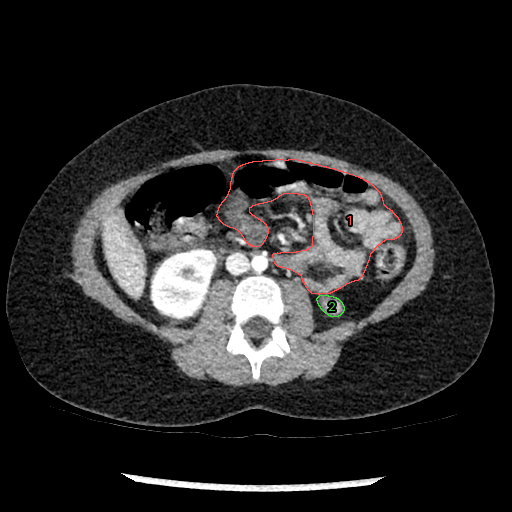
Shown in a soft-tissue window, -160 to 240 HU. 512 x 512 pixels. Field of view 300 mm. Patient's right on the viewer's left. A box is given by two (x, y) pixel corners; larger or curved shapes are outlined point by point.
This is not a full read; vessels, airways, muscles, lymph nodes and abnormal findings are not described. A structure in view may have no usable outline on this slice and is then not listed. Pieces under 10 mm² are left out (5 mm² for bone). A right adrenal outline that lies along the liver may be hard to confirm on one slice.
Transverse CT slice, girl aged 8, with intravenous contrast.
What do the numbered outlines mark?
1: small intestine
2: left kidney
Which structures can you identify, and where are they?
Liver at outline (112, 207) (119, 209) (147, 261) (144, 289) (137, 300) (128, 296) (120, 287) (113, 277) (104, 256) (102, 228) (104, 218). Large intestine at outline (199, 163) (216, 164) (228, 177) (225, 195) (206, 214) (211, 224) (210, 234) (191, 249) (146, 252) (122, 213) (124, 203) (149, 177); (374, 242)-(407, 281). Right kidney: outline (193, 250) (210, 250) (216, 257) (205, 299) (199, 310) (190, 317) (175, 319) (163, 315) (154, 307) (151, 300) (152, 272) (155, 266) (167, 256). Small intestine at outline (291, 158) (334, 168) (368, 181) (380, 192) (383, 203) (398, 217) (402, 226) (398, 237) (386, 239) (374, 249) (358, 280) (330, 293) (311, 293) (299, 274) (277, 266) (273, 261) (273, 253) (305, 250) (312, 245) (313, 215) (305, 195) (284, 193) (249, 208) (268, 228) (267, 236) (259, 246) (248, 244) (236, 229) (223, 224) (216, 216) (230, 188) (232, 173) (238, 166) (252, 161). The left kidney is at (316, 295)-(344, 316). Bones at outline (250, 277) (268, 278) (277, 285) (283, 311) (276, 323) (257, 313) (242, 321) (239, 327) (243, 332) (243, 338) (252, 349) (258, 351) (271, 340) (273, 330) (279, 327) (285, 333) (285, 339) (290, 348) (288, 352) (284, 351) (281, 357) (271, 355) (265, 358) (260, 365) (257, 378) (253, 376) (252, 367) (245, 355) (242, 353) (234, 354) (227, 349) (231, 331) (236, 324) (236, 315) (232, 310) (234, 292) (242, 281). Skin surface at outline (229, 84) (300, 88) (357, 104) (402, 132) (453, 183) (481, 233) (494, 291) (493, 317) (483, 347) (472, 365) (453, 383) (416, 403) (358, 419) (305, 419) (253, 409) (203, 425) (150, 427) (77, 409) (55, 397) (32, 376) (10, 325) (6, 287) (18, 237) (41, 194) (73, 157) (117, 124) (162, 102).